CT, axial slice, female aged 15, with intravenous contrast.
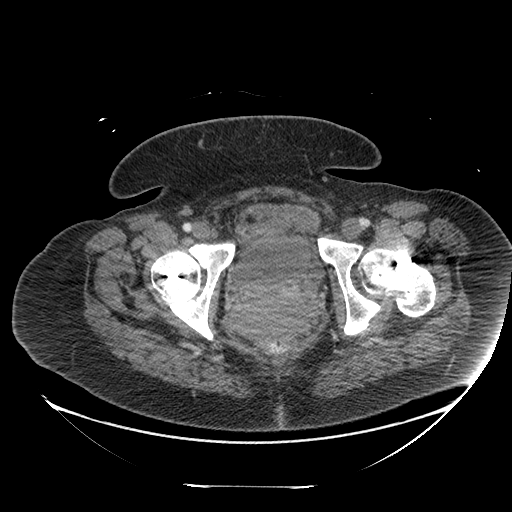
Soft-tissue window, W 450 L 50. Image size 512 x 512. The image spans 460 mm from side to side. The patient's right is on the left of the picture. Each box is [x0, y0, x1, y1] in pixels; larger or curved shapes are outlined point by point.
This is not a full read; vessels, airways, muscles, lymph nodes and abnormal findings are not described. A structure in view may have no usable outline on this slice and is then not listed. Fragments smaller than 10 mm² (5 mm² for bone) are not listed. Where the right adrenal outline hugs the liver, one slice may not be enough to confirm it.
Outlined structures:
| Organ or tissue | Where |
|---|---|
| Rectum | outline 291,338 297,340 297,346 294,350 290,351 281,359 275,358 271,354 264,351 260,346 261,342 263,341 280,341 |
| Uterus and cervix | outline 257,283 269,284 277,287 280,290 281,305 273,315 267,317 256,316 250,313 245,307 243,302 244,291 249,286 |
| Right femoral head | outline 173,251 186,253 195,260 199,267 198,289 189,300 181,303 170,303 163,299 158,294 151,281 151,268 154,262 164,254 |
| Left femoral head | outline 375,247 403,254 430,273 434,281 435,297 429,311 418,317 408,316 399,310 391,295 375,295 364,289 357,267 363,256 |
| Other bones | outline 225,243 234,245 234,255 230,263 220,272 210,299 208,326 213,337 209,339 177,316 170,306 172,304 187,302 194,296 199,296 206,284 207,270 196,261 188,250 195,244 214,245; outline 319,238 342,241 362,247 359,256 350,268 350,279 354,288 362,296 378,304 380,309 369,320 367,328 359,333 349,335 344,331 346,302 338,281 336,268 331,263 325,261 320,255 318,248; [397, 248, 408, 255] |
| Outer skin contour | outline 264,114 321,118 362,134 376,146 380,160 372,168 347,171 344,174 347,177 415,190 439,188 457,192 481,206 511,240 511,287 500,332 489,361 466,390 426,397 337,429 280,433 294,435 221,435 167,425 114,407 41,367 17,341 11,325 13,297 28,263 65,228 110,216 149,197 145,194 120,199 109,188 114,169 131,150 150,137 177,126 214,118 |